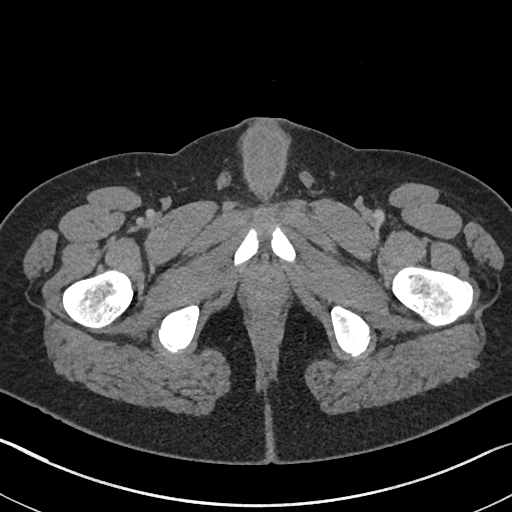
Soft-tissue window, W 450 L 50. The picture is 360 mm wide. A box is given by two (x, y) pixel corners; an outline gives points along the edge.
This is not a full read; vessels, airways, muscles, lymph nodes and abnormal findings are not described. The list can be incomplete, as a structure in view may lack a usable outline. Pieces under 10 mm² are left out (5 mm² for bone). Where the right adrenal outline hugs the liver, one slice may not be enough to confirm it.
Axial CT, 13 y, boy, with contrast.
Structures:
[{"structure": "prostate", "location": ["(245, 265)-(284, 307)"]},
{"structure": "right proximal femur", "location": ["outline (108, 270) (118, 270) (130, 279) (133, 295) (129, 305) (109, 325) (102, 328) (90, 328) (74, 321) (62, 304) (63, 292) (78, 280)"]},
{"structure": "left proximal femur", "location": ["outline (408, 266) (437, 270) (468, 281) (473, 289) (473, 302) (470, 308) (448, 325) (437, 327) (427, 323) (417, 313) (405, 306) (393, 293) (392, 281) (395, 275)"]},
{"structure": "other bones", "location": ["(158, 306)-(199, 351)", "outline (251, 230) (253, 230) (256, 234) (257, 249) (254, 254) (248, 259) (237, 264) (234, 261) (235, 253)", "(272, 228)-(295, 260)", "(332, 306)-(369, 355)"]},
{"structure": "skin surface", "location": ["outline (254, 117) (288, 120) (357, 148) (399, 150) (432, 158) (477, 178) (510, 203) (511, 397) (436, 433) (374, 453) (305, 465) (236, 467) (178, 461) (119, 447) (76, 431) (0, 393) (1, 219) (35, 187) (72, 168) (117, 154) (174, 152) (202, 136)"]}]